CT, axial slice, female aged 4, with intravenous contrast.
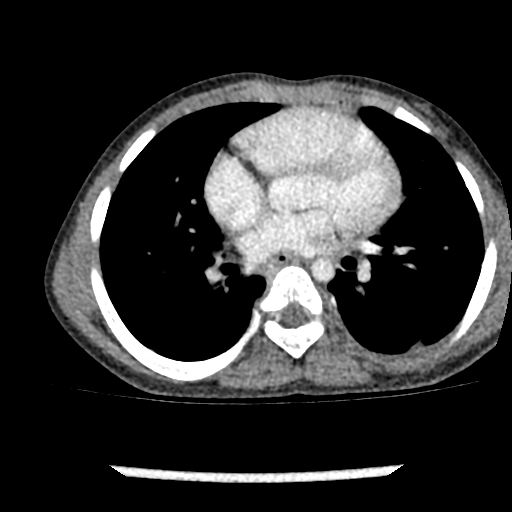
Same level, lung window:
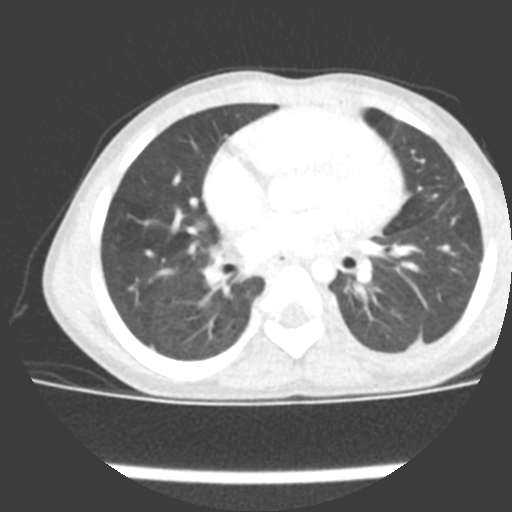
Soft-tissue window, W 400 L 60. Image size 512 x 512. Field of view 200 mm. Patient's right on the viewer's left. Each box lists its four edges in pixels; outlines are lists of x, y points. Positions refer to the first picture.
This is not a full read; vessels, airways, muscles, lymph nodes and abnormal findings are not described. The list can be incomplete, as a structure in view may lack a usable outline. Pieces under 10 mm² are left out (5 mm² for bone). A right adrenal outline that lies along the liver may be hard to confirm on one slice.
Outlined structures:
| Structure | Location |
|---|---|
| Vertebral canal | left=282, top=304, right=303, bottom=325 |
| Right lung | outline (225, 104) (274, 104) (276, 109) (229, 135) (211, 159) (203, 178) (201, 199) (221, 238) (209, 248) (210, 260) (201, 271) (211, 289) (210, 295) (219, 289) (228, 296) (230, 281) (241, 282) (253, 276) (262, 278) (264, 285) (251, 302) (245, 328) (232, 345) (204, 359) (175, 359) (145, 345) (122, 320) (104, 279) (100, 258) (102, 231) (110, 201) (124, 173) (138, 155) (177, 120) |
| Left lung | outline (366, 108) (381, 110) (420, 130) (443, 149) (471, 197) (483, 243) (479, 273) (457, 322) (438, 339) (425, 343) (420, 336) (404, 351) (396, 353) (376, 351) (363, 345) (350, 332) (338, 300) (329, 289) (329, 284) (342, 272) (350, 277) (353, 292) (366, 301) (373, 257) (398, 258) (418, 251) (414, 245) (394, 243) (387, 247) (375, 240) (409, 195) (404, 189) (402, 170) (390, 146) (362, 117) |
| Heart | outline (297, 107) (329, 110) (359, 122) (386, 149) (399, 175) (400, 196) (390, 215) (371, 234) (339, 251) (310, 255) (254, 247) (230, 234) (215, 218) (206, 201) (208, 174) (223, 147) (252, 124) |
| Esophagus | left=273, top=252, right=292, bottom=264 |
| Left nipple area | left=414, top=102, right=434, bottom=118 |
| Bone | left=90, top=187, right=110, bottom=241; outline (93, 269) (98, 273) (111, 304) (127, 330) (143, 346) (171, 360) (199, 362) (219, 356) (237, 344) (249, 331) (255, 311) (259, 315) (259, 321) (256, 329) (227, 365) (199, 379) (174, 379) (144, 365) (115, 336) (105, 320) (93, 292) (91, 283); outline (149, 130) (154, 131) (152, 137) (128, 165) (123, 170) (120, 170) (120, 163) (126, 152) (144, 132); outline (294, 266) (297, 266) (306, 272) (321, 299) (321, 311) (317, 315) (312, 313) (295, 299) (289, 301) (282, 308) (273, 312) (265, 311) (260, 306) (270, 292) (272, 282) (278, 274) (285, 268); outline (317, 318) (323, 326) (323, 332) (298, 357) (294, 357) (273, 341) (265, 331) (265, 324) (269, 320) (276, 322) (284, 329) (290, 329) (308, 324); left=394, top=107, right=429, bottom=131; outline (491, 241) (493, 242) (496, 250) (496, 264) (488, 294) (479, 313) (465, 332) (456, 339) (454, 339) (459, 331) (476, 288) (486, 250); outline (457, 162) (459, 162) (466, 168) (477, 184) (483, 203) (483, 209) (481, 212) (479, 211) (466, 185) (458, 168) |
| Body surface (skin) | outline (235, 73) (284, 78) (329, 75) (370, 78) (423, 98) (463, 129) (493, 170) (507, 199) (511, 235) (511, 281) (505, 317) (492, 345) (479, 359) (448, 379) (400, 391) (264, 399) (195, 399) (156, 395) (127, 384) (97, 362) (68, 334) (48, 301) (45, 271) (57, 233) (84, 180) (114, 139) (151, 106) (197, 82) |